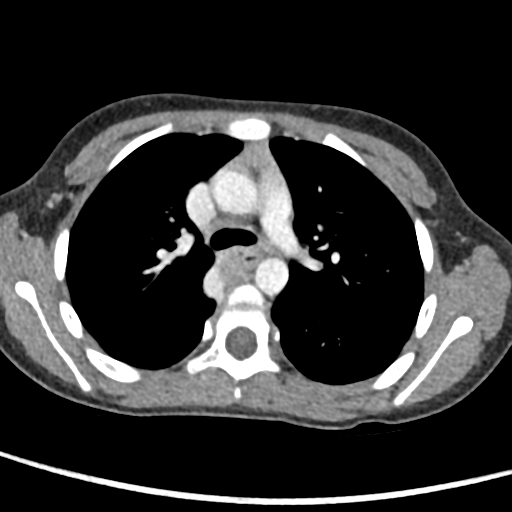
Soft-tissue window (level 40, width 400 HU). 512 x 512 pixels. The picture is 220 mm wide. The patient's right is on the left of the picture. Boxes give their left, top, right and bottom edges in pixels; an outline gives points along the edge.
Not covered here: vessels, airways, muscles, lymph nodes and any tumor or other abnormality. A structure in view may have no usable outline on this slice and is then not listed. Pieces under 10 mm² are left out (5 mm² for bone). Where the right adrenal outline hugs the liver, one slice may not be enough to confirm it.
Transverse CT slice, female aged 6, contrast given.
Anatomy:
The vertebral canal is at left=226, top=327, right=255, bottom=358. Right lung: outline (170, 134) (189, 134) (199, 138) (219, 134) (236, 140) (240, 147) (206, 177) (185, 190) (183, 207) (193, 229) (182, 225) (177, 234) (170, 232) (173, 248) (159, 247) (154, 254) (157, 262) (140, 272) (143, 276) (151, 276) (140, 290) (143, 292) (167, 266) (178, 259) (183, 260) (199, 241) (213, 257) (201, 277) (200, 286) (201, 293) (213, 301) (213, 310) (203, 321) (199, 340) (181, 358) (163, 367) (140, 367) (111, 355) (82, 322) (72, 301) (66, 275) (68, 249) (72, 229) (102, 181) (135, 150); area 45.7 cm². Left lung at outline (276, 138) (318, 144) (344, 154) (389, 192) (413, 227) (421, 261) (421, 304) (415, 322) (393, 360) (368, 377) (345, 383) (313, 379) (292, 362) (282, 346) (280, 328) (272, 310) (288, 285) (291, 264) (318, 274) (328, 266) (337, 266) (342, 255) (332, 248) (336, 233) (329, 233) (321, 244) (313, 248) (316, 252) (329, 253) (328, 259) (324, 260) (313, 255) (310, 244) (296, 232) (296, 210) (290, 184) (271, 148) (271, 142) with a hole (320, 220) (327, 225) (328, 231) (316, 243) (311, 236) (317, 232) (315, 223); area 46.5 cm². Thymus: outline (250, 143) (263, 143) (267, 146) (279, 171) (278, 174) (263, 171) (259, 167) (252, 164) (245, 164) (232, 168) (226, 167) (226, 165) (240, 155) (246, 146); area 1.7 cm². Esophagus at left=232, top=250, right=261, bottom=268. Bone at outline (19, 281) (27, 282) (33, 287) (39, 308) (47, 326) (56, 341) (71, 359) (79, 373) (89, 385) (88, 390) (82, 388) (71, 368) (54, 347) (46, 333) (46, 330) (42, 324) (37, 311) (25, 298) (20, 296) (16, 292) (15, 285); left=54, top=230, right=68, bottom=279; left=60, top=302, right=81, bottom=337; outline (88, 349) (95, 350) (114, 360) (125, 364) (137, 373) (138, 378) (133, 381) (124, 382) (109, 377) (99, 370) (90, 361) (87, 355); outline (168, 124) (171, 125) (171, 128) (168, 131) (153, 137) (137, 146) (116, 164) (109, 168) (114, 158) (131, 141) (148, 132) (151, 132); outline (233, 309) (241, 311) (258, 310) (262, 313) (269, 327) (267, 333) (268, 356) (278, 369) (276, 371) (257, 371) (239, 379) (218, 366) (208, 366) (191, 373) (188, 370) (189, 362) (201, 356) (212, 346) (216, 338) (218, 320) (226, 310) (231, 311) with a hole (237, 325) (244, 325) (251, 329) (256, 334) (258, 345) (255, 353) (242, 361) (233, 358) (224, 347) (226, 334); left=204, top=324, right=211, bottom=338; left=228, top=285, right=262, bottom=305; left=230, top=119, right=269, bottom=139; left=274, top=332, right=278, bottom=340; outline (328, 134) (332, 134) (347, 145) (359, 156) (363, 163) (361, 163) (347, 153) (324, 143) (323, 141); outline (408, 353) (413, 354) (413, 359) (402, 375) (387, 387) (374, 387) (374, 384) (380, 376) (396, 360); outline (461, 316) (468, 317) (472, 321) (472, 326) (470, 330) (452, 340) (442, 351) (425, 377) (401, 403) (396, 404) (394, 402) (395, 399) (418, 376) (426, 366) (449, 333) (453, 323); outline (417, 220) (426, 229) (432, 246) (433, 257) (432, 265) (429, 270) (425, 268) (424, 262) (420, 254) (415, 226); left=416, top=295, right=436, bottom=337. Body surface (skin) at outline (158, 93) (344, 106) (376, 114) (408, 130) (433, 152) (471, 208) (510, 237) (510, 354) (474, 390) (442, 411) (404, 423) (341, 430) (309, 429) (280, 422) (227, 417) (123, 415) (70, 401) (36, 383) (1, 357) (0, 352) (1, 191) (28, 178) (64, 135) (95, 110) (125, 98).